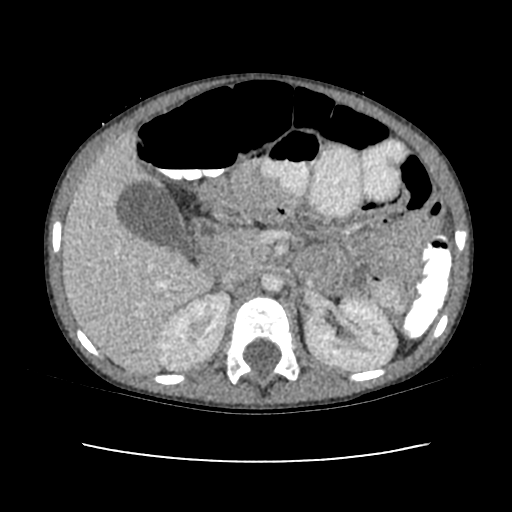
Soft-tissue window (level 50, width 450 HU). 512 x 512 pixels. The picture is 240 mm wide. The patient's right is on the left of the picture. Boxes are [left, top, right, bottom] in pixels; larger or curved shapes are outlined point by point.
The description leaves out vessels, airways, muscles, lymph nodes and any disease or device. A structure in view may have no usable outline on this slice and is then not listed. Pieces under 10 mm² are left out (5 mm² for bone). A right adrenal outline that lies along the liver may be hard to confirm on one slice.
Transverse CT slice, 3-year-old male, contrast-enhanced.
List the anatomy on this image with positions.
Liver: outline 129,128 133,129 134,154 143,174 129,178 113,194 109,209 114,221 134,240 178,256 210,283 206,292 174,308 158,325 152,340 152,354 159,369 152,374 134,373 121,367 91,341 72,313 62,271 63,232 72,198 100,155
Gallbladder: outline 139,177 158,183 169,194 188,237 195,246 196,252 193,255 162,249 141,241 118,223 112,210 114,199 126,183
Large intestine: outline 254,78 280,79 325,92 382,120 393,133 381,143 357,150 325,139 311,129 293,128 225,172 195,182 179,182 158,176 139,161 136,130 142,121 213,86; outline 436,233 446,236 452,245 453,265 449,291 442,309 427,331 420,338 408,341 402,337 399,323 416,289 424,240
Right kidney: outline 219,290 224,290 229,295 230,301 223,335 215,352 204,363 186,371 173,372 161,367 155,358 154,340 165,320 185,305
Duodenum: [193, 216, 227, 280]; [289, 246, 327, 284]
Small intestine: outline 294,129 310,130 327,142 360,153 397,137 421,157 433,174 445,200 447,213 442,229 426,235 421,241 415,283 397,325 380,304 360,290 351,289 334,299 318,290 328,275 330,261 327,252 307,234 273,224 236,223 198,209 195,184 226,173
Pancreas: [215, 227, 271, 271]
Spinal canal: [243, 337, 281, 371]
Left kidney: outline 350,292 359,292 376,304 386,314 397,335 398,345 393,356 379,367 358,372 339,371 318,362 307,349 302,309 312,306 326,308 328,311 323,317 337,329 336,334 340,337 346,330 333,311
Bones: [52, 222, 61, 251]; [77, 330, 97, 355]; [155, 374, 183, 384]; outline 257,297 276,301 286,313 288,331 292,339 292,351 298,368 295,379 289,379 274,371 281,359 281,350 275,342 265,336 255,337 244,347 242,357 250,370 242,374 235,383 229,378 227,352 232,341 237,311 244,303; [351, 369, 383, 381]; [434, 315, 447, 337]; [455, 231, 466, 249]
Skin surface: outline 237,72 291,74 356,91 359,96 419,129 453,169 471,220 471,284 463,312 450,339 437,357 413,377 338,403 288,409 226,409 170,401 117,387 93,372 64,336 46,287 44,230 54,189 67,163 96,130 125,110 181,87 182,83